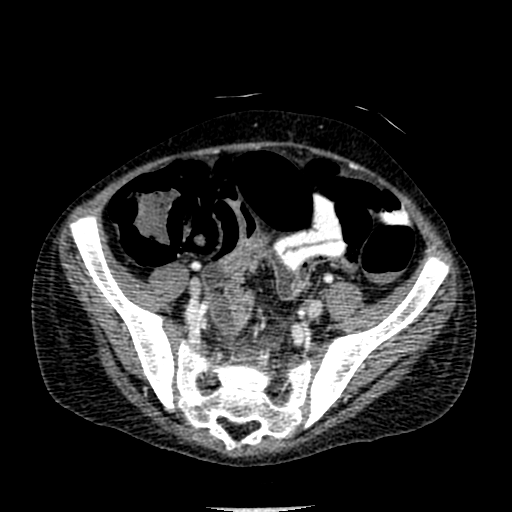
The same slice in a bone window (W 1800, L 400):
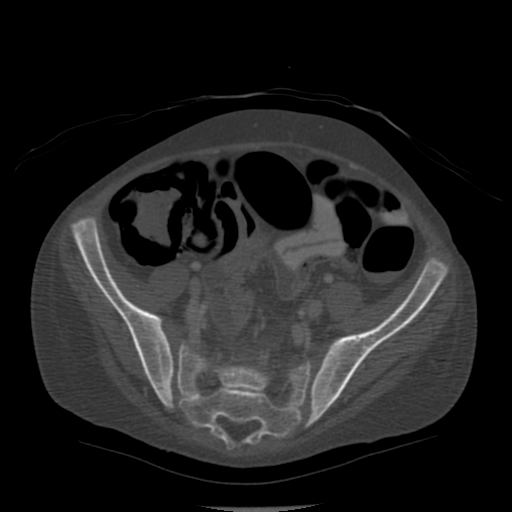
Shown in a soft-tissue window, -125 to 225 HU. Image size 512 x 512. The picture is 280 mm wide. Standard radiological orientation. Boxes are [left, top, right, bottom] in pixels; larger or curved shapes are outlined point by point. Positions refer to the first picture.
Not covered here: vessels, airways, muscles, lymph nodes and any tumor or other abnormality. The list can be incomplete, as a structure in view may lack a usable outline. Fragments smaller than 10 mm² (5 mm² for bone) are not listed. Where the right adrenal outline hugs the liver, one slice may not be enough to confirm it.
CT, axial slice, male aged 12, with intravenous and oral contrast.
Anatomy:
| Structure | Location |
|---|---|
| Small bowel | outline 314,192 322,194 334,204 346,250 338,257 319,263 303,289 288,298 284,295 278,281 270,251 275,241 282,236 304,230 311,225; [379, 190, 409, 225] |
| Large bowel | outline 245,150 275,152 301,172 312,158 323,157 374,182 379,222 385,226 409,226 415,234 413,255 403,274 392,283 381,285 372,281 358,264 347,259 349,245 344,238 337,203 322,191 312,189 309,223 296,230 275,233 267,256 245,273 255,299 253,314 236,342 223,343 216,334 206,302 201,278 204,258 200,254 191,254 156,267 138,265 120,245 117,226 108,218 107,207 112,196 130,180 146,172 155,172 173,160 192,157 210,163 225,153 |
| Bone | outline 87,217 95,219 105,262 123,295 133,304 162,320 161,327 173,360 171,408 164,405 156,394 144,373 124,320 106,299 85,265 71,224; outline 182,342 205,363 194,378 194,386 203,397 223,386 216,370 243,366 267,379 261,391 277,408 282,408 287,405 294,390 292,371 309,362 309,381 303,403 298,408 300,423 282,437 264,434 257,443 244,443 242,441 246,437 261,428 261,422 257,419 235,421 218,415 215,422 234,443 228,449 208,427 196,427 178,404 183,396 177,386 178,351; outline 432,257 447,266 448,270 426,305 408,324 377,345 362,360 340,395 306,427 311,413 311,385 330,345 338,338 367,331 382,322 406,298 426,262 |
| Body surface (skin) | outline 245,109 313,114 358,128 389,153 442,218 472,279 476,331 467,381 453,405 438,419 409,433 345,445 286,463 232,467 161,449 93,423 63,407 49,393 35,352 31,296 37,258 55,221 79,195 140,153 195,124 |